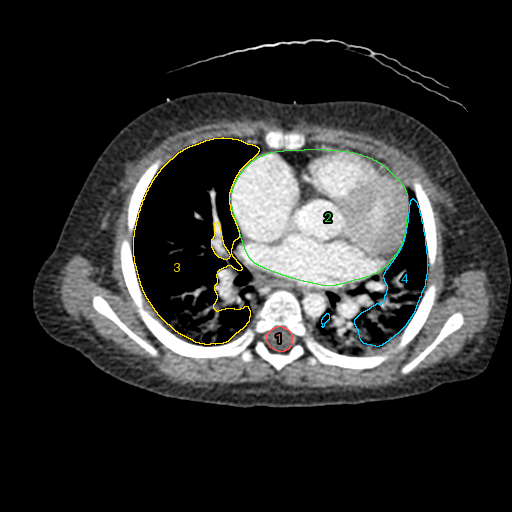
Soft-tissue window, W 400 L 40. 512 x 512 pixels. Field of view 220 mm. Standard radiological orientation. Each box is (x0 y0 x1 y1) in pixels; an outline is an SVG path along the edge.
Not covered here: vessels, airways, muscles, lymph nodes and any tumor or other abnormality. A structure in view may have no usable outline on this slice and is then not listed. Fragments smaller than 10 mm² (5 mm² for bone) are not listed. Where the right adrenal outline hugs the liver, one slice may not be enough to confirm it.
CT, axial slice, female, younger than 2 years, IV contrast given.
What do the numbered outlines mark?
1: spinal canal
2: heart
3: right lung
4: left lung
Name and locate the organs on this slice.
Right lung: outline M222 137L255 145L259 151L239 171L229 193L231 213L239 230L231 253L242 269L228 265L217 272L214 286L217 299L213 307L217 311L248 306L250 316L246 325L228 341L204 344L175 331L146 298L134 263L133 236L142 200L160 169L183 149Z with a hole M216 222L230 255L226 259L219 257L211 246Z
Heart: outline M304 149L348 151L367 156L385 166L404 186L407 193L404 238L394 257L376 273L336 285H321L271 271L248 257L230 199L237 177L259 156Z
Esophagus: (256 278 296 286)
Spinal canal: (266 326 292 351)
Left lung: (321 313 329 327); outline M412 198L419 207L425 235L428 264L425 286L414 313L397 334L379 346L366 344L359 338L354 319L384 299L387 286L383 274L403 243Z
Skeleton: outline M96 296L102 298L118 319L130 331L148 344L155 351V353L152 354L149 352L130 337L115 322L100 313L93 305V300Z; outline M125 241L129 246L131 254L140 293L141 308L167 331L186 343L202 347H217L228 344L247 332L252 334L251 340L235 355L217 357H190L181 355L167 347L144 321L139 311L140 308L134 301L126 285L121 266V249Z; outline M155 164L157 165V167L145 189L135 216V220L132 227L130 228L128 224V209L132 195L142 176L149 168Z; (256 342 302 369); (257 291 304 335); (266 132 303 149); outline M309 341L315 343L324 349L343 356L383 357L384 359L372 367L360 369L347 368L338 365L324 363L315 355L308 346Z; outline M432 286L434 288L433 302L425 321L416 334L409 341L401 346L400 344L402 341V337L408 325L415 315L424 296Z; outline M456 313H459L462 317L461 325L444 337L415 366L408 371L404 372L403 369L434 342L446 322Z; outline M416 184L420 186L425 194L433 214L436 239V252L433 262L430 261L426 233L424 228V221L416 194Z
Outer skin contour: outline M201 92H231L296 103L372 102L399 110L435 133L456 159L510 249L507 299L510 303L484 366L466 379L397 399L311 407H238L167 397L130 385L109 375L51 336L36 315L34 285L95 162L112 139L145 111L167 100Z